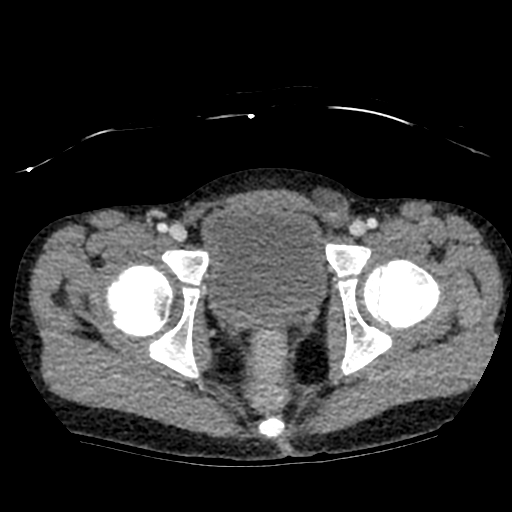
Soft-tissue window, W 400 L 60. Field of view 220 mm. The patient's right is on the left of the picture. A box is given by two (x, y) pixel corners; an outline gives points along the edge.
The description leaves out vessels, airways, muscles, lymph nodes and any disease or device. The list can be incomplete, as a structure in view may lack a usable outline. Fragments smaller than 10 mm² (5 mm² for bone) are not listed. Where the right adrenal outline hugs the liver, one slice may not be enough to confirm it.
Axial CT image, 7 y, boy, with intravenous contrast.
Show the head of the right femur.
Outline (133, 266) (148, 266) (157, 270) (165, 277) (171, 290) (169, 314) (164, 323) (149, 334) (136, 334) (117, 327) (106, 302) (107, 291) (112, 281) (120, 272).
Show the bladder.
Outline (240, 205) (297, 212) (312, 219) (319, 229) (326, 277) (325, 295) (321, 301) (299, 310) (282, 324) (235, 325) (221, 317) (210, 302) (210, 256) (203, 240) (202, 224) (212, 214).
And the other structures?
- Rectum: outline (261, 329) (278, 330) (287, 337) (285, 384) (289, 396) (283, 409) (275, 415) (264, 415) (254, 411) (246, 403) (242, 394) (248, 348) (254, 334)
- Head of the left femur: outline (393, 260) (405, 260) (418, 266) (434, 279) (438, 289) (435, 307) (419, 321) (405, 327) (388, 325) (378, 319) (369, 309) (364, 294) (368, 278) (379, 267)
- Remaining bones: outline (185, 287) (199, 290) (191, 332) (192, 353) (197, 368) (196, 377) (184, 375) (152, 358) (149, 354) (150, 344) (173, 329) (181, 319) (184, 309) (182, 289); (162, 250)-(208, 285); (259, 418)-(283, 436); (326, 244)-(370, 277); outline (354, 278) (357, 280) (355, 285) (355, 301) (358, 313) (368, 326) (372, 326) (388, 335) (391, 339) (391, 345) (363, 367) (346, 374) (341, 367) (346, 348) (346, 319) (340, 290) (337, 285) (340, 281)
- Body surface (skin): outline (255, 168) (308, 171) (371, 197) (430, 199) (463, 206) (482, 216) (510, 242) (511, 271) (507, 298) (510, 303) (487, 363) (467, 398) (445, 423) (417, 437) (353, 452) (267, 461) (169, 455) (95, 439) (71, 429) (38, 389) (19, 351) (12, 328) (16, 275) (30, 242) (46, 226) (72, 214) (110, 206) (172, 201) (221, 176)